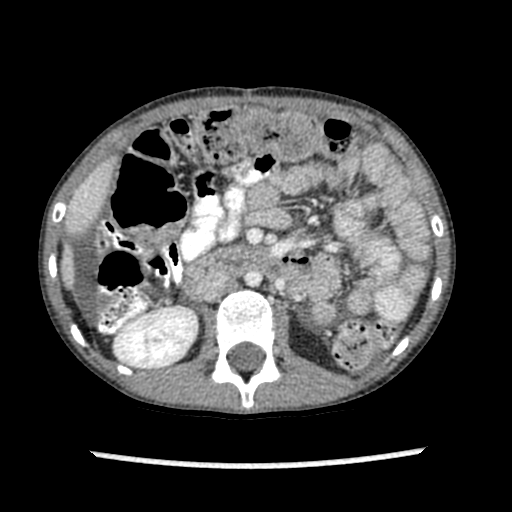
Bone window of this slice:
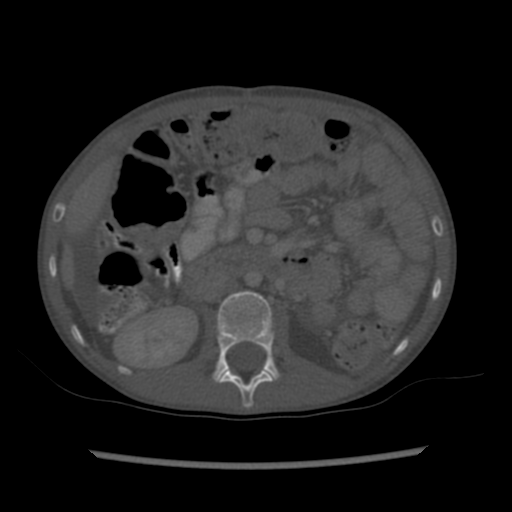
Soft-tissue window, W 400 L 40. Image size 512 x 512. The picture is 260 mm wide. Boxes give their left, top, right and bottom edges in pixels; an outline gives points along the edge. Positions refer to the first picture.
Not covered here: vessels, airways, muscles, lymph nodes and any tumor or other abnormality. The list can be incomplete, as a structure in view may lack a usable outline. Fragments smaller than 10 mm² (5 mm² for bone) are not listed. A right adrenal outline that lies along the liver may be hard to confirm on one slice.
Transverse CT slice, 9-year-old female, with intravenous and oral contrast.
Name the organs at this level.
Liver, small bowel, large bowel, right kidney, duodenum and vertebral canal.
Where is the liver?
At left=60, top=243, right=74, bottom=290; outline (115, 153) (117, 157) (100, 208) (81, 233) (76, 236) (67, 235) (64, 230) (65, 215) (74, 193) (90, 172); area 6.8 cm².
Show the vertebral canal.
At left=228, top=342, right=262, bottom=371.
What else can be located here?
- Small bowel: outline (363, 136) (383, 141) (396, 155) (411, 182) (431, 235) (429, 275) (402, 323) (393, 322) (373, 311) (357, 315) (345, 306) (352, 281) (363, 273) (333, 230) (330, 210) (337, 202) (376, 187) (360, 172) (344, 186) (332, 191) (327, 191) (327, 184) (322, 183) (293, 196) (282, 193) (279, 206) (293, 218) (289, 227) (282, 230) (248, 227) (239, 239) (216, 245) (184, 263) (179, 284) (173, 289) (162, 287) (133, 251) (116, 246) (99, 250) (95, 247) (96, 226) (103, 216) (140, 246) (156, 248) (171, 242) (185, 228) (194, 210) (192, 169) (195, 167) (228, 166) (268, 151) (283, 169) (313, 159) (337, 165) (351, 151) (355, 141); left=307, top=251, right=341, bottom=326; area 67.7 cm²
- Large bowel: outline (110, 249) (125, 250) (140, 260) (147, 277) (145, 292) (155, 307) (128, 320) (113, 334) (103, 336) (98, 333) (95, 326) (94, 266) (99, 255); outline (233, 104) (261, 106) (276, 113) (302, 110) (347, 118) (355, 124) (353, 139) (347, 153) (337, 159) (317, 153) (306, 159) (286, 162) (271, 150) (264, 150) (221, 164) (203, 164) (178, 153) (174, 171) (191, 205) (189, 218) (179, 232) (168, 241) (148, 246) (117, 228) (107, 215) (107, 201) (119, 156) (129, 140) (139, 130) (156, 122); outline (381, 317) (394, 325) (402, 325) (401, 334) (395, 344) (385, 353) (374, 355) (362, 371) (352, 372) (340, 367) (331, 355) (332, 339) (337, 325) (352, 318) (365, 318) (374, 322); area 58.1 cm²
- Right kidney: outline (168, 306) (184, 306) (191, 309) (197, 317) (197, 333) (184, 354) (172, 363) (155, 368) (137, 368) (119, 361) (113, 351) (113, 342) (118, 332) (136, 318); area 10.4 cm²
- Duodenum: outline (230, 244) (270, 246) (273, 255) (277, 257) (292, 252) (306, 253) (312, 266) (312, 282) (307, 298) (298, 301) (290, 297) (286, 289) (286, 278) (283, 276) (269, 280) (261, 272) (248, 271) (237, 277) (231, 277) (211, 267) (205, 271) (199, 284) (198, 292) (201, 299) (193, 300) (186, 296) (182, 290) (186, 267) (207, 252); area 10.5 cm²
- Bone: left=48, top=255, right=56, bottom=277; left=53, top=203, right=65, bottom=221; left=71, top=325, right=84, bottom=344; left=118, top=365, right=131, bottom=374; outline (247, 290) (259, 294) (269, 304) (273, 332) (272, 357) (279, 374) (276, 379) (262, 382) (256, 387) (252, 396) (253, 403) (249, 407) (243, 405) (242, 395) (233, 383) (220, 383) (212, 377) (219, 356) (217, 314) (220, 305) (230, 294) with a hole (243, 340) (258, 344) (267, 354) (260, 372) (247, 384) (231, 372) (225, 359) (227, 350); left=393, top=338, right=408, bottom=355; left=432, top=216, right=442, bottom=236; left=432, top=278, right=441, bottom=299
- Body surface (skin): outline (211, 86) (298, 87) (362, 102) (399, 126) (433, 171) (445, 197) (454, 231) (456, 260) (451, 294) (437, 327) (423, 348) (404, 369) (373, 392) (334, 406) (276, 413) (230, 414) (161, 407) (132, 399) (107, 384) (80, 362) (54, 327) (40, 288) (38, 243) (44, 210) (56, 184) (85, 147) (121, 117) (157, 98)